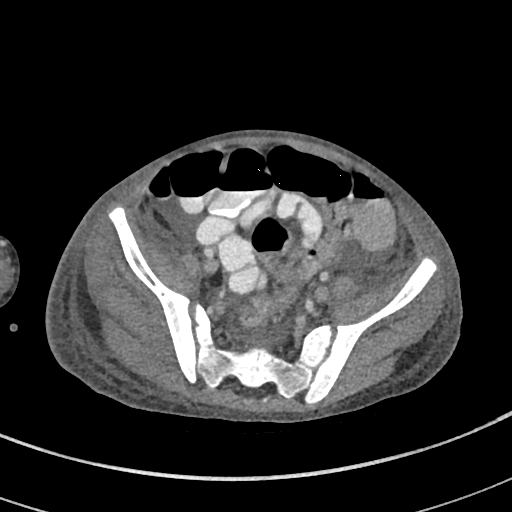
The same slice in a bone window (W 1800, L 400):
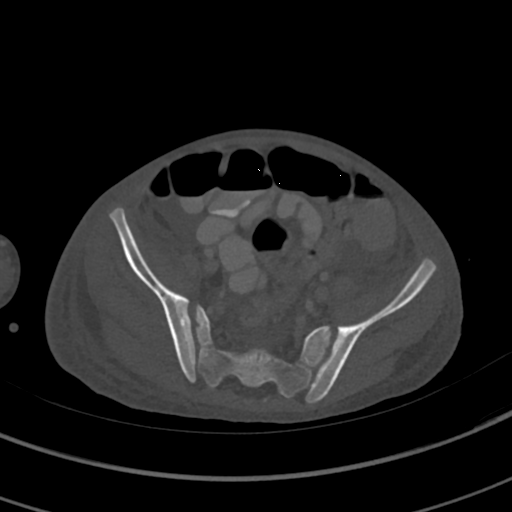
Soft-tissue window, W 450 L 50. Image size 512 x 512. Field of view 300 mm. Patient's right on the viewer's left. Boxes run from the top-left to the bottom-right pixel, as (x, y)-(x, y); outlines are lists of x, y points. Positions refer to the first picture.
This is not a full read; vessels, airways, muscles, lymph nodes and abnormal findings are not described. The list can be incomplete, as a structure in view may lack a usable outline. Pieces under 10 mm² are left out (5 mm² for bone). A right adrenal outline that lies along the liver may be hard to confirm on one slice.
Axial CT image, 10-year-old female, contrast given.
Outlined structures:
[{"structure": "large intestine", "location": ["outline (280, 142) (325, 156) (370, 177) (390, 197) (398, 232) (394, 244) (382, 250) (367, 250) (356, 240) (342, 241) (339, 260) (320, 270) (301, 288) (288, 311) (277, 321) (270, 322) (264, 308) (249, 302) (251, 292) (265, 290) (269, 285) (268, 273) (250, 243) (252, 225) (268, 215) (283, 221) (296, 220) (300, 251) (310, 260) (316, 256) (325, 233) (318, 208) (300, 193) (280, 191) (274, 186) (249, 191) (216, 190) (203, 209) (195, 214) (186, 214) (154, 198) (148, 192) (148, 186) (161, 166) (186, 152) (252, 146) (265, 159) (269, 148)"], "area": "63.7 cm²"},
{"structure": "small intestine", "location": ["outline (274, 188) (281, 193) (299, 194) (317, 209) (323, 223) (323, 234) (316, 254) (311, 258) (303, 254) (300, 223) (295, 218) (281, 219) (267, 213) (251, 224) (248, 240) (267, 274) (268, 284) (264, 289) (237, 293) (228, 287) (228, 275) (220, 263) (218, 247) (200, 244) (194, 232) (215, 192) (270, 191)"], "area": "23.2 cm²"},
{"structure": "rectum", "location": ["outline (245, 306) (260, 308) (265, 312) (265, 322) (261, 327) (257, 329) (248, 329) (242, 325) (239, 319) (239, 312)"], "area": "1.9 cm²"},
{"structure": "bones", "location": ["outline (118, 207) (123, 209) (138, 249) (153, 274) (167, 288) (189, 300) (187, 312) (191, 321) (191, 333) (195, 347) (195, 380) (193, 382) (186, 377) (179, 364) (161, 302) (136, 275) (126, 259) (116, 227) (109, 216)", "outline (197, 305) (203, 308) (209, 320) (209, 335) (213, 345) (235, 356) (253, 350) (263, 350) (272, 357) (292, 364) (301, 357) (306, 336) (314, 329) (326, 325) (331, 333) (329, 343) (320, 361) (310, 368) (308, 384) (289, 397) (283, 395) (278, 384) (272, 380) (256, 386) (247, 385) (233, 373) (227, 372) (212, 387) (198, 369) (201, 346) (196, 333) (199, 325) (195, 318)", "outline (425, 258) (431, 260) (436, 268) (423, 287) (405, 305) (375, 321) (359, 335) (328, 392) (321, 399) (309, 403) (306, 396) (310, 385) (319, 367) (331, 353) (337, 335) (337, 327) (339, 325) (357, 324) (384, 308) (400, 292)"]},
{"structure": "skin surface", "location": ["(1, 237)-(19, 304)", "outline (247, 129) (306, 134) (354, 153) (403, 188) (438, 227) (457, 267) (461, 328) (450, 357) (423, 385) (358, 411) (316, 421) (287, 424) (224, 421) (130, 407) (95, 391) (55, 358) (45, 327) (48, 292) (62, 253) (89, 208) (111, 187) (144, 166) (211, 136)"]}]